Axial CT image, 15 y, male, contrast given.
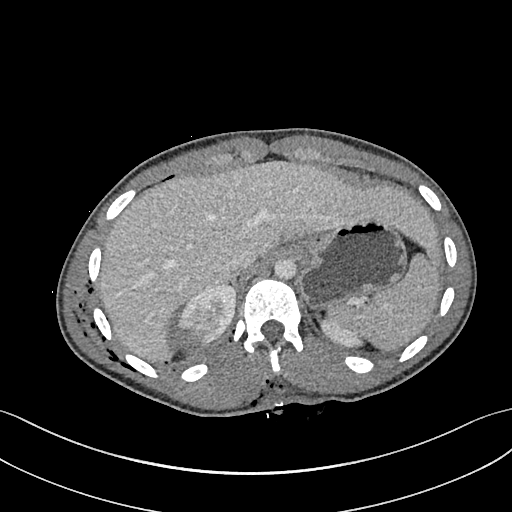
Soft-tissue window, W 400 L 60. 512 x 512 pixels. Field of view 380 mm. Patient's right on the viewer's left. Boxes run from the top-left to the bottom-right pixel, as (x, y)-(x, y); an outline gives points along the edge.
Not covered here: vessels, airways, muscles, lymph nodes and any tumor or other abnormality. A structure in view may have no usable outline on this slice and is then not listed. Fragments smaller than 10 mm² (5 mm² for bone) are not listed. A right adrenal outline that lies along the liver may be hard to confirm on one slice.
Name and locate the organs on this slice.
- Spinal canal: (262, 320)-(283, 338)
- Liver: outline (272, 161) (309, 163) (357, 188) (387, 184) (412, 195) (426, 209) (437, 229) (441, 250) (439, 266) (417, 241) (393, 224) (374, 215) (361, 216) (279, 241) (257, 254) (227, 282) (204, 287) (191, 295) (173, 322) (170, 364) (149, 361) (119, 342) (104, 303) (101, 268) (108, 238) (125, 208) (146, 190) (175, 178)
- Spleen: outline (418, 252) (426, 255) (436, 266) (440, 290) (429, 318) (420, 331) (403, 346) (392, 350) (383, 349) (326, 313) (342, 303) (360, 306) (387, 293) (404, 279) (413, 256)
- Stomach: outline (363, 218) (374, 218) (399, 234) (406, 250) (403, 274) (380, 291) (355, 295) (321, 309) (310, 307) (300, 287) (304, 258) (291, 242)
- Right kidney: outline (224, 284) (230, 285) (236, 296) (235, 310) (229, 325) (215, 340) (201, 350) (191, 354) (182, 353) (175, 342) (175, 328) (185, 305) (199, 292)
- Left kidney: outline (325, 319) (329, 319) (351, 331) (357, 335) (363, 341) (363, 343) (359, 346) (351, 347) (333, 341) (320, 328) (320, 323)
- Bones: (88, 248)-(101, 280); outline (96, 308) (102, 312) (110, 326) (111, 337) (109, 339) (101, 332) (95, 322) (93, 313); outline (130, 190) (134, 192) (134, 195) (130, 201) (116, 216) (108, 219) (106, 214) (111, 204) (119, 196); outline (127, 354) (135, 356) (150, 365) (154, 370) (156, 377) (146, 375) (133, 367) (126, 359); (181, 364)-(207, 381); outline (262, 280) (275, 280) (285, 284) (292, 290) (300, 314) (297, 325) (297, 332) (303, 346) (300, 351) (283, 336) (284, 325) (274, 318) (267, 319) (261, 325) (260, 331) (264, 338) (251, 344) (252, 352) (244, 347) (248, 337) (246, 329) (243, 330) (237, 340) (234, 339) (236, 325) (239, 320) (246, 322) (243, 314) (246, 295) (255, 284); (270, 348)-(279, 371); (345, 356)-(372, 373); outline (420, 336) (425, 336) (427, 338) (423, 347) (410, 358) (400, 361) (401, 355) (404, 350); outline (420, 186) (425, 186) (429, 188) (436, 195) (440, 203) (439, 209) (433, 208) (426, 201) (419, 191); (440, 288)-(454, 315); (444, 237)-(456, 266)
- Skin surface: outline (282, 128) (326, 130) (381, 146) (412, 162) (443, 191) (465, 227) (476, 273) (471, 309) (449, 346) (408, 379) (368, 397) (322, 411) (291, 404) (273, 414) (252, 411) (225, 417) (180, 411) (128, 389) (85, 363) (62, 334) (56, 296) (66, 257) (84, 223) (104, 196) (136, 166) (174, 146) (226, 132) (276, 131)